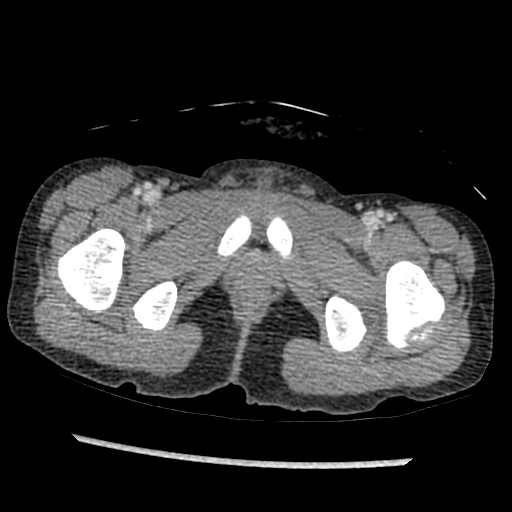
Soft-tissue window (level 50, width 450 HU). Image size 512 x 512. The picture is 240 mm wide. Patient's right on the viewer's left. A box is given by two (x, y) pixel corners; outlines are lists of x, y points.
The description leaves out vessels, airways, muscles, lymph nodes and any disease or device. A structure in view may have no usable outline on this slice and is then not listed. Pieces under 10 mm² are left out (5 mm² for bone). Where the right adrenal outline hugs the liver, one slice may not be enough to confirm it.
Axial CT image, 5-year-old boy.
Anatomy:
| Organ or tissue | Where |
|---|---|
| Upper right femur | outline (104, 230) (115, 231) (122, 237) (124, 244) (122, 264) (115, 295) (110, 305) (103, 309) (92, 309) (68, 290) (61, 273) (60, 263) (68, 252) (95, 233) |
| Upper left femur | outline (400, 261) (416, 265) (425, 274) (441, 295) (444, 307) (440, 315) (417, 329) (407, 343) (395, 345) (389, 340) (386, 332) (386, 282) (390, 268) |
| Remaining bones | outline (168, 281) (174, 283) (177, 292) (176, 301) (172, 312) (166, 324) (161, 329) (153, 330) (145, 328) (135, 317) (133, 307) (148, 290); outline (241, 216) (245, 216) (249, 220) (250, 234) (247, 239) (229, 255) (220, 254) (218, 252) (218, 248) (221, 239) (226, 230) (237, 218); outline (276, 217) (280, 218) (285, 223) (292, 238) (292, 245) (289, 254) (286, 257) (281, 255) (280, 252) (273, 246) (268, 239) (267, 229) (272, 220); outline (334, 296) (352, 304) (360, 312) (362, 322) (366, 330) (359, 343) (354, 348) (347, 351) (338, 351) (335, 349) (329, 342) (327, 336) (325, 308) (328, 301); (412, 330)-(431, 339) |
| Body surface (skin) | outline (98, 157) (183, 173) (196, 173) (228, 160) (274, 160) (303, 168) (346, 192) (391, 193) (454, 208) (479, 229) (492, 262) (493, 336) (485, 367) (471, 385) (454, 394) (427, 401) (394, 399) (369, 411) (349, 415) (302, 413) (267, 407) (252, 402) (231, 388) (184, 399) (159, 398) (124, 387) (96, 383) (59, 367) (23, 343) (10, 323) (7, 299) (16, 241) (24, 214) (41, 184) (65, 165) |